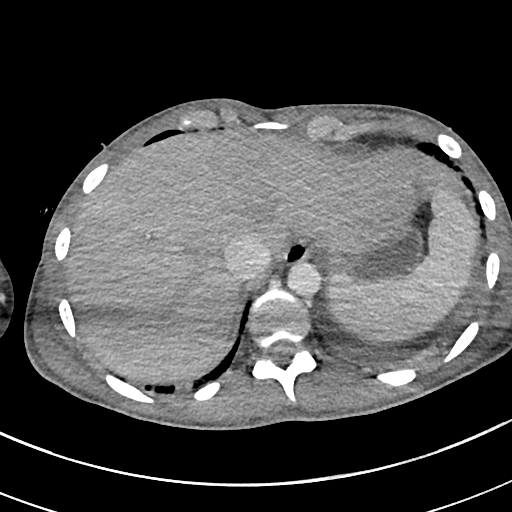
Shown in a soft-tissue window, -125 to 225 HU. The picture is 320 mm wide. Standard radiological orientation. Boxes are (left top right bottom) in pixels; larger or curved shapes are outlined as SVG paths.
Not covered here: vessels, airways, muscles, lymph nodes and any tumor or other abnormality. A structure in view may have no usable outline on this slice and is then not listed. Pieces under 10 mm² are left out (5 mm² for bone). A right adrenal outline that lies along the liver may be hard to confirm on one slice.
Transverse CT slice, boy, 16 years old, with contrast.
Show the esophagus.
Outline M295 239H301L305 241L308 244L309 252L307 256L300 262L289 267H284L280 262L282 252L286 245Z.
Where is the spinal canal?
Outline M280 339L289 340L293 345L294 349L291 359L284 363L277 362L270 353L271 345L275 341Z.
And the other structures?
Right lung: (214 352 232 375)
Left lung: outline M424 143L433 144L438 147L447 156L449 162L446 163L441 161L433 155H430L420 149L419 145Z
Liver: outline M220 130H249L288 136L318 145L352 163L394 148H411L449 167L465 190L459 194L447 186L435 185L430 197L416 203L397 232L362 252L339 253L303 237L291 238L281 249L274 265L245 284L224 349L210 369L180 383H145L130 379L99 359L78 324L66 275L67 254L76 221L93 192L136 150L177 136Z
Spleen: outline M438 186L451 190L462 200L476 227L474 258L461 294L439 322L420 335L374 342L353 334L338 323L328 309L327 288L331 277L342 274L373 286L409 276L429 255L428 230L434 216L432 194Z
Stomach: outline M409 225L414 227L421 235L422 254L417 265L405 276L390 281L368 284L338 269V264L343 259L368 252L394 237Z
Skeleton: outline M65 228H67L70 233L68 249L66 254L61 259H58L55 252V243L61 231Z; outline M63 300H65L68 303L73 317L74 335L72 336L66 329L59 313V305Z; outline M103 164L107 166L104 176L92 190L87 193L85 192L83 189L85 179L90 172Z; outline M108 375L133 386L144 395L150 398L152 401L143 402L122 395L109 385L106 380V377Z; outline M214 382H217L219 386L216 392L211 397L206 400L196 399L194 396L196 392L208 384Z; outline M302 351H306L309 353L315 362V366L310 371L300 372L294 378V398L292 400L287 395L283 386L277 379L271 377L257 378L252 372L254 366L259 360H269L274 365L284 371L291 364L295 355L298 352Z; outline M274 288L289 294L294 300L291 301L280 297H276L262 302L257 307L254 305L260 297Z; (255 122 285 128); outline M281 330L291 335L301 337L297 341H294L286 337L277 339L267 346H263L261 344L262 340Z; outline M406 369L413 370L415 375L410 381L405 384L392 385L378 378V376L383 373Z; outline M440 135L449 136L457 143L460 148L459 156L452 157L440 147L438 142V138Z; outline M474 322L477 324L478 329L471 341L458 354L446 361V357L460 336Z; outline M481 191L486 192L493 200L495 207V215L493 219H490L482 209L479 199V194Z; outline M492 253L496 254L498 257L499 268L496 279L493 285L490 287L488 285L486 275V264L489 256Z
Outer skin contour: (1 265 17 333); outline M207 98H227L263 108L303 104L393 105L426 114L451 129L483 163L510 207V353L429 395L379 413L330 421H287L237 431H196L139 421L82 401L44 378L26 352L20 315L55 206L79 173L110 141L162 110Z